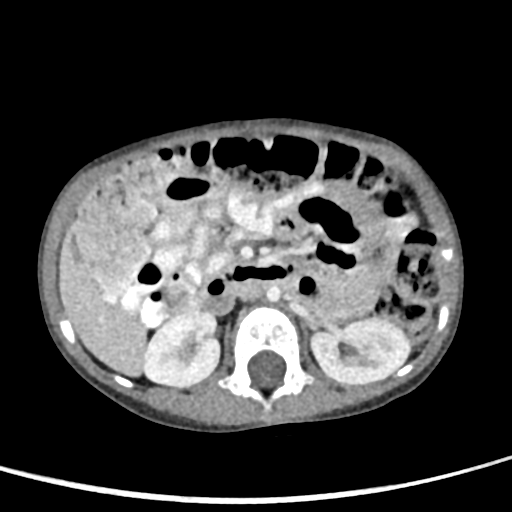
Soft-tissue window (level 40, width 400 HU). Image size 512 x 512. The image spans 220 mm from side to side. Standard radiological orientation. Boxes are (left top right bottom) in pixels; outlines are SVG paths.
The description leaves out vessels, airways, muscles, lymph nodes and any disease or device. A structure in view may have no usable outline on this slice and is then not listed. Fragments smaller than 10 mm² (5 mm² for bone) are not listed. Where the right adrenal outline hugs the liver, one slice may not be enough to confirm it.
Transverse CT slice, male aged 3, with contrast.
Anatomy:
Liver: outline M67 234L70 236L75 266L89 288L145 329L140 375H126L107 365L85 345L76 331L64 307L59 285L60 256Z
Large intestine: outline M250 133H287L349 142L383 161L395 175L398 186L388 193L370 196L341 181L318 179L300 183L278 194H267L251 185L214 175L176 172L168 176L153 195L158 212L147 229L146 237L153 246L184 244L190 248L203 275L196 291L198 307L182 311L151 329L104 298L88 283L76 261L71 228L80 204L102 180L132 158L164 146Z; outline M420 226L431 228L437 234L443 289L431 332L424 342L414 347L403 328L393 321L370 313V309L388 282L403 236L410 229Z
Right kidney: outline M194 311L205 312L215 319L213 337L219 345L217 364L207 377L191 385L178 387L152 381L144 372V357L151 338L172 318Z
Small intestine: outline M180 173L218 178L272 197L319 181L339 182L369 198L401 189L419 216L420 224L409 227L402 234L389 275L367 314L345 323L329 322L317 317L282 289V285L296 272L294 258L306 255L313 246L315 237L312 234L295 241L243 239L235 247L232 263L207 274L189 244L151 242L148 232L160 212L155 201L156 193L166 180Z
Duodenum: outline M253 262H289L295 268L291 276L281 282L242 284L234 295L231 308L225 313H212L200 304L198 300L199 289L203 280L209 274L228 266Z
Spinal canal: (251 353 282 386)
Left kidney: outline M372 318L385 320L405 334L410 345L405 361L384 379L368 383H346L328 376L314 356L311 348L312 336L318 332H326L333 337L344 356H355L358 352L347 339L344 328L352 322Z
Bones: (60 320 74 342); (118 378 129 385); outline M262 307L279 311L294 328L299 366L311 377V382L305 384L295 394L291 392L273 397L276 390L284 384L287 365L280 354L267 348L257 351L247 362L250 379L248 386L259 394L260 400L251 396L237 395L219 383L234 372L236 365L234 349L242 320L253 310Z; (400 366 409 374); (440 306 448 325); (442 250 451 258)
Skin surface: outline M265 117L321 121L375 134L397 144L418 161L445 198L461 243L463 295L455 333L440 361L420 384L381 407L355 416L225 433L190 431L154 423L96 389L70 365L55 344L44 319L37 283L38 249L46 218L68 180L88 162L118 146L197 124Z